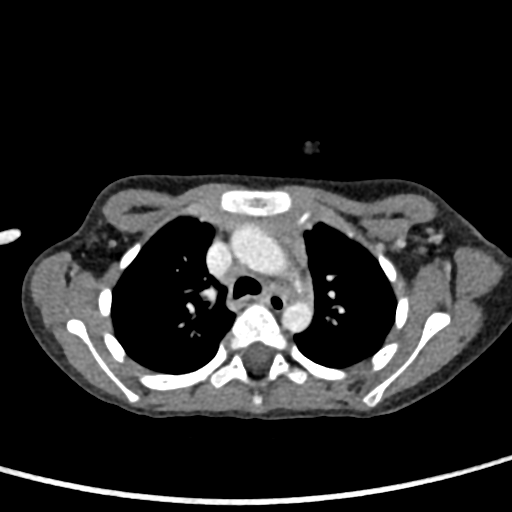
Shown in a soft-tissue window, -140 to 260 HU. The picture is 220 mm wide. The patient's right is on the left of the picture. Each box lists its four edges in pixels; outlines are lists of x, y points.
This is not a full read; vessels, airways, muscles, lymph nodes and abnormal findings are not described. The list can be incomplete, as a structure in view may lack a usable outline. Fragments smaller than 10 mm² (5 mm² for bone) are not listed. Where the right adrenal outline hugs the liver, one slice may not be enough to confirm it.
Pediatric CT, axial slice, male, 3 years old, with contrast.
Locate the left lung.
Outline (320, 224) (360, 246) (377, 263) (395, 303) (393, 320) (379, 346) (372, 353) (346, 365) (319, 363) (305, 355) (296, 341) (296, 336) (314, 325) (316, 290) (306, 234) with a hole (333, 271) (343, 275) (328, 284) (323, 276) with a hole (337, 301) (341, 301) (348, 312) (338, 318) (340, 325) (337, 328) (330, 324) (323, 326) (323, 316) (328, 307).
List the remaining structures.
- Vertebral canal: outline (252, 346) (261, 346) (267, 349) (270, 354) (270, 363) (268, 367) (263, 371) (254, 371) (250, 369) (245, 363) (245, 356)
- Right lung: outline (180, 218) (189, 219) (192, 224) (206, 224) (212, 233) (203, 254) (207, 271) (201, 277) (203, 284) (198, 288) (178, 288) (183, 296) (195, 293) (197, 301) (188, 299) (183, 304) (188, 317) (178, 321) (174, 329) (187, 328) (187, 340) (193, 351) (195, 339) (205, 335) (194, 326) (196, 321) (202, 320) (202, 312) (211, 312) (221, 300) (233, 315) (233, 320) (217, 341) (212, 357) (194, 369) (174, 373) (145, 365) (126, 350) (116, 334) (112, 299) (120, 279) (143, 248) (162, 229)
- Thymus: left=224, top=216, right=244, bottom=229; outline (276, 217) (286, 219) (298, 232) (303, 243) (305, 253) (305, 263) (303, 265) (298, 261) (293, 249) (287, 243) (269, 233) (259, 224) (261, 220)
- Esophagus: outline (272, 282) (282, 284) (287, 289) (287, 305) (281, 312) (275, 311) (262, 303) (252, 301) (252, 298) (260, 297) (268, 285)
- Bone: outline (72, 319) (79, 320) (84, 325) (89, 341) (97, 354) (112, 374) (128, 390) (138, 397) (136, 400) (131, 401) (128, 398) (122, 389) (98, 363) (89, 346) (77, 334) (72, 333) (68, 330) (67, 323); left=99, top=289, right=111, bottom=315; left=104, top=333, right=124, bottom=361; left=120, top=244, right=139, bottom=267; outline (221, 345) (225, 350) (225, 358) (204, 379) (201, 379) (184, 387) (163, 390) (148, 387) (141, 380) (144, 376) (177, 376) (195, 372) (205, 366) (215, 357); outline (235, 356) (238, 356) (241, 360) (245, 370) (246, 380) (233, 377) (219, 387) (216, 387) (211, 381) (212, 376) (222, 368) (228, 366); outline (231, 191) (284, 192) (288, 195) (290, 204) (285, 210) (275, 210) (271, 213) (262, 215) (250, 214) (243, 211) (229, 211) (223, 208) (221, 203) (222, 196) (226, 192); outline (253, 305) (261, 305) (271, 314) (279, 329) (279, 333) (285, 342) (283, 347) (279, 348) (269, 345) (259, 339) (254, 340) (245, 346) (232, 346) (235, 338) (232, 330) (237, 319); outline (278, 354) (283, 358) (283, 360) (287, 364) (306, 372) (307, 378) (303, 382) (294, 383) (287, 379) (280, 372) (273, 379) (271, 379) (270, 369) (275, 357); outline (294, 346) (304, 357) (313, 363) (326, 368) (338, 370) (342, 372) (344, 375) (339, 379) (326, 379) (314, 375) (293, 357) (292, 348); outline (434, 313) (446, 314) (449, 317) (449, 322) (427, 340) (414, 358) (385, 387) (380, 398) (374, 404) (370, 405) (364, 401) (365, 397) (393, 375) (409, 359) (418, 346) (426, 321); left=372, top=344, right=396, bottom=370; left=379, top=255, right=395, bottom=280; left=396, top=298, right=408, bottom=327
- Body surface (skin): outline (298, 172) (342, 179) (401, 179) (436, 193) (486, 237) (510, 252) (510, 330) (430, 395) (394, 413) (366, 419) (243, 420) (140, 415) (108, 403) (82, 388) (36, 340) (22, 306) (25, 276) (42, 252) (78, 226) (96, 198) (112, 183) (144, 174) (276, 175)